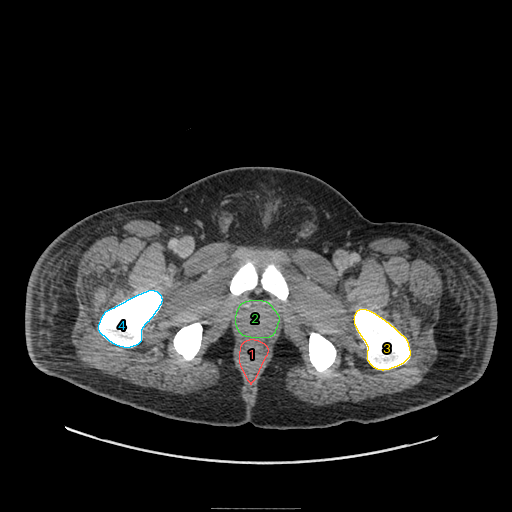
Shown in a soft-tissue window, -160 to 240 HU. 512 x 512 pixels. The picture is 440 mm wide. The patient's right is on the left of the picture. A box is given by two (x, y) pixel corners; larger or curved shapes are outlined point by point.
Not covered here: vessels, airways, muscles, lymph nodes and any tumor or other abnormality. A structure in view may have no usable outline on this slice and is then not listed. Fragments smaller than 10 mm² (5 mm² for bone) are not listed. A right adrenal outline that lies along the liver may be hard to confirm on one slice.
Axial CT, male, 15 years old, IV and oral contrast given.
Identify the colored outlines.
1: rectum
2: prostate
3: left proximal femur
4: right proximal femur
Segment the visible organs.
Rectum: (239, 339)-(268, 384); 6.7 cm²
Prostate: (235, 300)-(279, 337); 10.4 cm²
Right proximal femur: outline (148, 290) (157, 291) (161, 295) (162, 301) (153, 316) (142, 328) (141, 341) (138, 344) (130, 347) (119, 346) (109, 341) (99, 332) (98, 324) (105, 311); 16.6 cm²
Left proximal femur: (353, 309)-(410, 370); 16.1 cm²
Other bones: (173, 323)-(202, 360); (230, 262)-(257, 295); (261, 265)-(288, 300); (309, 333)-(336, 372)
Skin surface: outline (246, 166) (285, 168) (309, 174) (337, 190) (369, 220) (427, 226) (468, 250) (489, 279) (497, 307) (493, 348) (477, 380) (436, 403) (382, 421) (360, 423) (349, 420) (329, 427) (269, 429) (247, 423) (209, 425) (163, 417) (53, 377) (32, 362) (24, 331) (26, 289) (38, 258) (58, 235) (101, 210) (140, 200) (159, 200) (206, 176)